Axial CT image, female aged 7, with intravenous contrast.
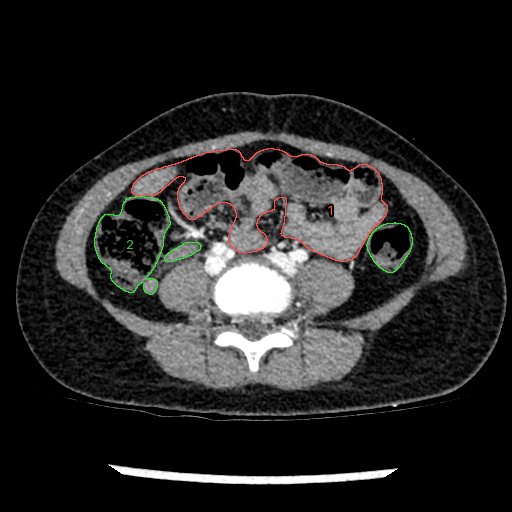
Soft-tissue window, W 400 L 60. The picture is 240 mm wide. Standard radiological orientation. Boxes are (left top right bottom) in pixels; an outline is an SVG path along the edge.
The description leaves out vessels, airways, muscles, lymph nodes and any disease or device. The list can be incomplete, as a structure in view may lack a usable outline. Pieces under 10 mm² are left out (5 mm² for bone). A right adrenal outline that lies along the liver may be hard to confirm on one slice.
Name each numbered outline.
1: small intestine
2: large intestine
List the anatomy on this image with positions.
The small intestine is at outline M267 148L279 149L291 156L311 154L321 162L341 165L349 170L363 163L379 173L381 199L387 205V211L355 257L346 261L335 260L309 249L297 239L281 235L284 197L276 199L274 209L263 213L257 220V227L267 238L266 245L256 251L239 252L228 240L236 216L229 203H217L195 219H189L182 212L177 191L184 177H177L155 195L131 192L133 183L146 172L198 154L236 149L248 160Z; 37.0 cm². Large intestine: outline M135 196L160 200L170 221L157 262L146 277L157 281L152 294L144 291L143 282L133 292L117 286L110 278V269L98 258L94 246L100 218L104 214L118 215L125 199Z; (164 242 201 261); (366 222 412 272); 16.3 cm². Bones: outline M246 263H254L275 271L289 286L291 294L287 305L282 310L279 312L264 313L260 311L233 314L223 311L218 306L215 300L217 285L226 274Z; outline M282 328H285L293 333L294 336L290 337L292 341L291 345L284 347L275 346L267 349L260 356L258 360V368L255 371H252L250 369L248 360L241 349L234 345L220 346L215 342L217 337L221 333L227 331L240 334L244 338L252 342L258 341L268 334L279 332Z. Skin surface: outline M224 92L307 94L351 106L404 137L469 194L493 234L509 297L495 343L484 363L467 382L445 395L395 407L276 419L193 414L109 403L68 389L43 368L24 338L16 308L20 256L41 207L74 171L144 123L185 102Z.